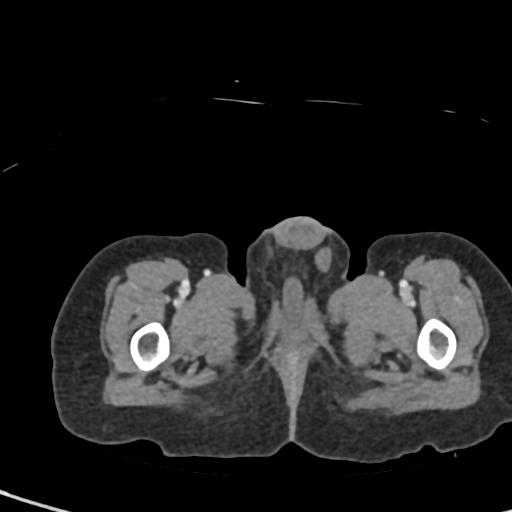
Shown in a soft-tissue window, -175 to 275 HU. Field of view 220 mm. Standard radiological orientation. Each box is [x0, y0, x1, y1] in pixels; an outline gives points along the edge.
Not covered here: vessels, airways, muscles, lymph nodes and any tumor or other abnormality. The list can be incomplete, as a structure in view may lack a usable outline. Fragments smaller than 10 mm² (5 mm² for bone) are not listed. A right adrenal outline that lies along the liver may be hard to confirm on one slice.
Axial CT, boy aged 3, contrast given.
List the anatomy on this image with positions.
- Gonad (testis): [315, 246, 331, 272]
- Left proximal femur: [417, 319, 455, 368]
- Other bones: [130, 322, 169, 370]
- Outer skin contour: outline 296,217 309,218 327,226 356,254 391,235 414,232 452,234 475,245 509,276 510,425 463,449 420,451 380,463 331,460 293,447 261,457 183,458 168,455 145,443 95,443 66,428 59,417 53,394 52,332 68,291 98,252 131,236 206,234 238,257 264,231